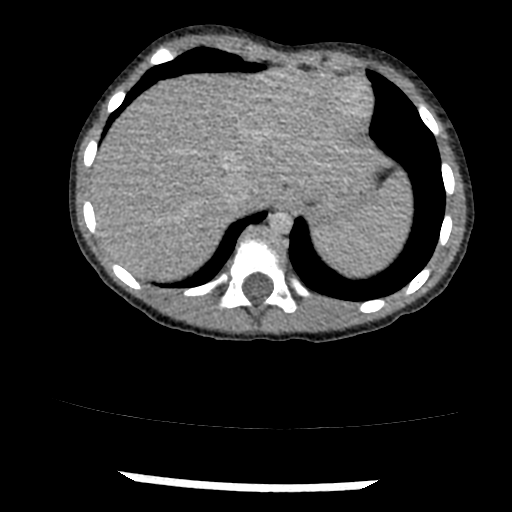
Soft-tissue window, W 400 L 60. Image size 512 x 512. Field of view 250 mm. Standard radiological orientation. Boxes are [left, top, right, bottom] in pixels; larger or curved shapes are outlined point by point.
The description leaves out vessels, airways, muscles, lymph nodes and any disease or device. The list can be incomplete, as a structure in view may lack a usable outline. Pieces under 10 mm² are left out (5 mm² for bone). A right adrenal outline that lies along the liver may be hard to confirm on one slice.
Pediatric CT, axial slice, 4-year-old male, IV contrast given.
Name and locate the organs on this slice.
Liver: outline 274,68 298,72 328,71 317,84 326,114 341,128 366,139 392,165 336,183 310,188 285,187 279,193 277,203 230,219 207,257 185,275 168,280 142,278 119,264 98,239 90,189 98,154 119,118 151,88 173,78 192,75 249,77; area 90.1 cm²
Right lung: outline 195,48 212,48 233,54 247,63 248,69 245,71 239,69 227,71 189,71 172,77 158,79 138,93 125,106 122,106 127,94 151,68 171,62 185,52; outline 245,219 247,219 248,221 247,224 240,231 229,256 219,268 219,270 210,279 203,283 195,285 183,284 182,283 196,275 210,262 218,251 230,227 239,220; area 7.6 cm²
Vertebral canal: outline 254,273 264,274 272,282 271,292 259,304 255,304 252,302 243,291 244,280
Esophagus: [281, 188, 303, 203]
Left lung: outline 369,72 395,85 415,107 421,121 433,135 439,153 445,205 431,256 404,285 392,293 371,299 341,299 312,289 296,272 290,260 290,233 295,220 300,218 303,221 311,247 325,266 345,280 362,282 386,271 400,257 412,233 416,213 410,175 371,136 376,96; area 25.1 cm²
Stomach: outline 370,175 376,175 379,182 373,197 363,205 338,217 319,217 307,212 304,197 309,190 350,182; area 5.0 cm²
Spleen: outline 393,173 404,174 410,188 411,220 407,235 395,256 381,269 361,277 347,275 318,250 309,218 337,219 362,208 375,197 381,185; area 14.9 cm²
Heart: outline 340,72 356,72 361,74 371,88 372,114 369,127 364,133 352,131 338,123 331,117 323,104 319,91 320,83 333,74; area 6.0 cm²
Bone: [83, 202, 96, 232]; [84, 140, 96, 166]; [108, 91, 124, 111]; [113, 265, 139, 289]; [151, 48, 172, 63]; outline 224,274 227,277 226,279 217,283 204,294 190,296 184,293 191,288 213,282; outline 247,240 253,240 258,243 262,242 276,257 277,267 283,274 289,296 295,305 293,311 287,312 277,304 266,302 273,291 273,280 266,273 258,270 248,274 241,284 241,290 249,302 248,305 238,305 231,308 221,305 222,298 232,279 230,270 238,249; [293, 280, 308, 295]; [360, 300, 384, 312]; [406, 270, 429, 294]; [419, 106, 438, 133]; [440, 216, 452, 244]; [442, 164, 454, 193]
Body surface (skin): outline 200,25 234,27 285,44 338,41 369,46 401,62 429,89 457,136 473,198 473,222 467,247 451,279 433,299 383,327 342,339 225,340 162,325 127,302 101,279 82,253 70,219 70,165 76,141 102,95 142,51 170,32